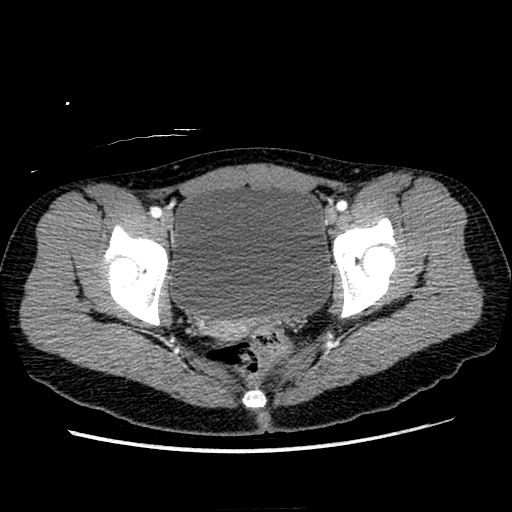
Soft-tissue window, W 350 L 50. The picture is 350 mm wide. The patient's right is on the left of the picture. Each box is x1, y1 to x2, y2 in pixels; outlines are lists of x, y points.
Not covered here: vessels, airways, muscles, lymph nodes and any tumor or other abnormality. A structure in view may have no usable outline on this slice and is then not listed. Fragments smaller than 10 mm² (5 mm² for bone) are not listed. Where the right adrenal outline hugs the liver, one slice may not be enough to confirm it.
CT, axial slice, 15 y, girl, IV contrast given.
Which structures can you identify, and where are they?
| Organ or tissue | Where |
|---|---|
| Right femoral head | x1=110 y1=259 x2=136 y2=285 |
| Urinary bladder | outline [234, 188, 296, 190, 318, 200, 329, 256, 330, 288, 326, 300, 316, 310, 293, 317, 224, 320, 192, 314, 175, 302, 170, 280, 175, 264, 175, 217, 179, 205, 196, 194] |
| Uterus and cervix | x1=203 y1=320 x2=254 y2=340 |
| Rectum | outline [260, 326, 272, 326, 281, 330, 289, 339, 291, 348, 283, 359, 259, 379, 246, 379, 231, 369, 208, 361, 204, 357, 206, 350, 242, 341] |
| Left femoral head | x1=364 y1=248 x2=394 y2=278 |
| Other bones | outline [116, 226, 119, 226, 130, 237, 150, 239, 159, 244, 166, 253, 167, 266, 158, 297, 159, 323, 157, 325, 148, 323, 130, 313, 110, 293, 108, 281, 110, 279, 115, 284, 127, 286, 137, 276, 136, 266, 128, 259, 121, 258, 112, 263, 106, 261, 105, 254]; x1=243 y1=391 x2=265 y2=407; outline [383, 218, 386, 218, 391, 224, 395, 243, 393, 245, 377, 243, 363, 256, 356, 257, 354, 264, 373, 278, 386, 277, 389, 280, 388, 288, 372, 304, 359, 312, 343, 317, 341, 314, 344, 301, 343, 287, 333, 253, 334, 240, 350, 229, 373, 227] |
| Skin surface | outline [249, 147, 284, 148, 350, 162, 416, 168, 448, 176, 464, 185, 485, 210, 510, 262, 510, 295, 492, 348, 467, 362, 450, 378, 387, 411, 317, 431, 231, 441, 202, 441, 143, 431, 99, 411, 74, 405, 37, 382, 20, 354, 1, 296, 1, 252, 25, 211, 43, 195, 71, 182, 145, 170, 215, 150] |